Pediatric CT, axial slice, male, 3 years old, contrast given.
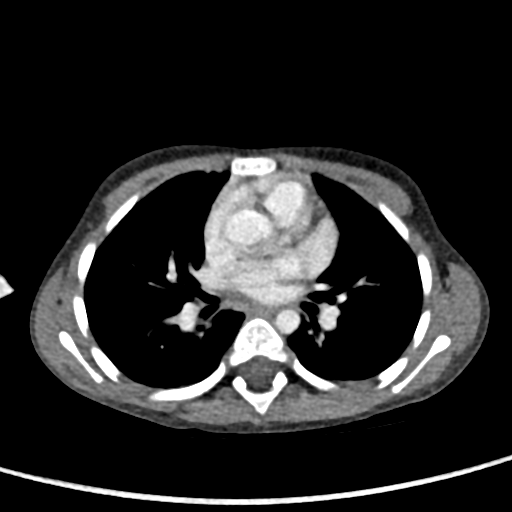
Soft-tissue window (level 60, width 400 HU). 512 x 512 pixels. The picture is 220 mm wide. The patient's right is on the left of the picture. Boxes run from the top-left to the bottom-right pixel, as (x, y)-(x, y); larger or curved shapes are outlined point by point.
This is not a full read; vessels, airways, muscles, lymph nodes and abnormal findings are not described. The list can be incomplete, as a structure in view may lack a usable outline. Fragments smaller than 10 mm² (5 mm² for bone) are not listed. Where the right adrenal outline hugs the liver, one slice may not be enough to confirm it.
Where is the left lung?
Outline (318, 179) (346, 188) (374, 210) (413, 255) (419, 273) (419, 314) (409, 340) (388, 365) (366, 377) (319, 375) (300, 360) (290, 344) (290, 339) (304, 328) (315, 348) (323, 351) (326, 336) (338, 328) (338, 321) (343, 315) (341, 306) (351, 292) (363, 286) (378, 288) (382, 284) (370, 281) (367, 271) (342, 291) (333, 293) (330, 301) (314, 297) (318, 292) (325, 293) (338, 287) (322, 280) (321, 276) (332, 265) (342, 239) (338, 220) (318, 190).
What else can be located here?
- Right lung: outline (194, 172) (222, 174) (225, 179) (203, 220) (203, 258) (198, 266) (190, 259) (185, 262) (193, 292) (191, 298) (174, 313) (156, 320) (144, 335) (149, 338) (155, 330) (176, 327) (182, 337) (190, 335) (196, 339) (195, 352) (199, 354) (207, 332) (220, 313) (236, 312) (243, 318) (229, 344) (219, 352) (217, 364) (208, 372) (203, 369) (197, 378) (169, 384) (145, 383) (123, 371) (98, 342) (86, 310) (86, 281) (96, 253) (134, 207) (167, 182) with a hole (172, 244) (176, 247) (179, 279) (188, 287) (178, 285) (174, 292) (162, 292) (143, 282) (150, 279) (166, 283) (163, 274)
- Heart: outline (264, 177) (292, 178) (310, 187) (327, 208) (337, 236) (331, 259) (315, 278) (295, 297) (273, 304) (257, 301) (224, 285) (210, 269) (205, 251) (206, 224) (219, 195) (233, 184)
- Esophagus: (242, 300)-(279, 319)
- Vertebral canal: (246, 361)-(273, 387)
- Bone: outline (62, 331) (64, 331) (70, 336) (82, 358) (102, 378) (101, 381) (97, 382) (79, 360) (61, 343) (59, 339) (59, 334); (73, 296)-(87, 335); (78, 244)-(95, 281); (92, 348)-(118, 380); outline (135, 195) (137, 196) (137, 198) (132, 206) (109, 230) (107, 230) (106, 226) (110, 218) (122, 205); outline (222, 363) (225, 368) (222, 376) (211, 387) (200, 394) (195, 395) (193, 397) (177, 400) (159, 400) (152, 398) (154, 394) (161, 391) (179, 389) (197, 384) (209, 377); (230, 318)-(286, 365); (232, 158)-(274, 175); outline (279, 372) (281, 372) (285, 376) (286, 382) (268, 404) (263, 413) (258, 411) (235, 388) (233, 384) (233, 381) (237, 377) (240, 377) (245, 382) (245, 389) (247, 391) (253, 394) (264, 394) (270, 392) (273, 389) (274, 378); outline (295, 360) (297, 360) (308, 372) (322, 380) (331, 383) (333, 387) (324, 389) (309, 382) (295, 370); (379, 358)-(407, 387); outline (380, 204) (383, 204) (392, 212) (407, 229) (408, 235) (406, 239) (384, 215) (380, 209); outline (440, 335) (445, 335) (450, 339) (449, 345) (441, 351) (434, 354) (399, 391) (392, 391) (392, 388) (395, 385) (403, 381) (420, 364) (427, 355) (436, 338); (414, 311)-(429, 347); (418, 254)-(431, 293)
- Body surface (skin): outline (186, 144) (250, 148) (338, 146) (377, 156) (404, 171) (422, 192) (446, 237) (478, 276) (487, 296) (487, 328) (468, 364) (444, 388) (411, 405) (346, 425) (271, 434) (225, 434) (166, 427) (102, 405) (63, 383) (44, 364) (30, 334) (31, 308) (48, 268) (106, 177) (142, 154)